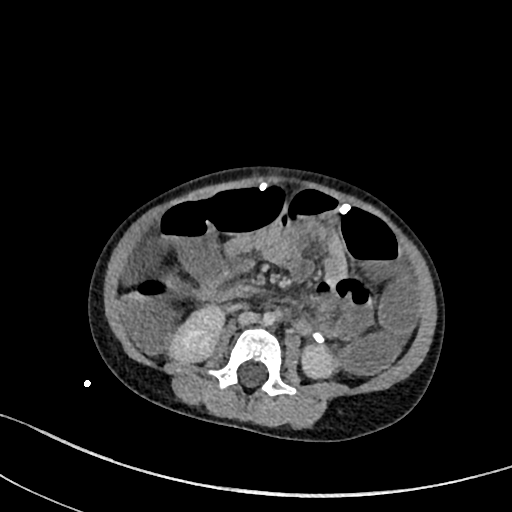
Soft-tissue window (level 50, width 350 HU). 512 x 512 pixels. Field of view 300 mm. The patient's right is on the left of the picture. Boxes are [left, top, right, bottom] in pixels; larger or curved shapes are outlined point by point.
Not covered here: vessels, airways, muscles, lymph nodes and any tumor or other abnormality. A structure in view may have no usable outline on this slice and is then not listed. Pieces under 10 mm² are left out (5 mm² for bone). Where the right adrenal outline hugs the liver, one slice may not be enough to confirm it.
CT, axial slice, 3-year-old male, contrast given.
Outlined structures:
Gallbladder: outline 153,233 162,236 167,241 167,250 164,254 154,253 145,247 147,237. Small intestine at outline 303,186 319,188 340,201 336,232 345,258 351,268 379,294 373,312 375,324 348,340 327,340 318,330 301,336 292,324 297,308 292,278 286,270 266,261 258,261 253,269 257,294 207,303 194,300 201,287 227,273 224,242 273,225 286,210 290,194. Large intestine at outline 263,182 275,182 286,188 287,202 280,216 272,224 252,233 235,236 219,233 225,272 195,290 162,355 142,353 126,328 119,299 122,271 133,250 139,245 158,256 169,252 170,242 158,230 157,220 173,204 209,196 224,188; outline 352,205 380,216 394,230 411,266 420,301 419,321 400,354 389,367 366,378 346,375 338,365 337,352 342,345 383,328 377,311 387,281 378,284 368,279 345,251 338,223 342,213. Right kidney: outline 205,306 217,306 225,312 225,321 213,351 208,357 199,361 181,362 173,359 168,354 174,333 195,311. Left kidney: outline 310,343 320,344 329,351 334,365 334,372 329,377 323,379 312,379 304,373 301,364 301,354 304,347. Bones at outline 247,330 264,330 275,338 279,347 279,377 284,384 294,390 292,393 271,395 263,389 269,377 269,372 267,366 257,355 253,355 243,361 237,367 236,381 234,383 224,387 220,385 218,378 213,372 224,368 228,364 238,339. The skin surface is at outline 244,166 298,168 353,184 376,197 398,216 431,257 444,299 441,350 423,395 391,425 353,439 314,442 281,439 202,421 138,395 111,371 100,355 90,330 88,293 96,262 114,231 135,210 164,192 212,172.